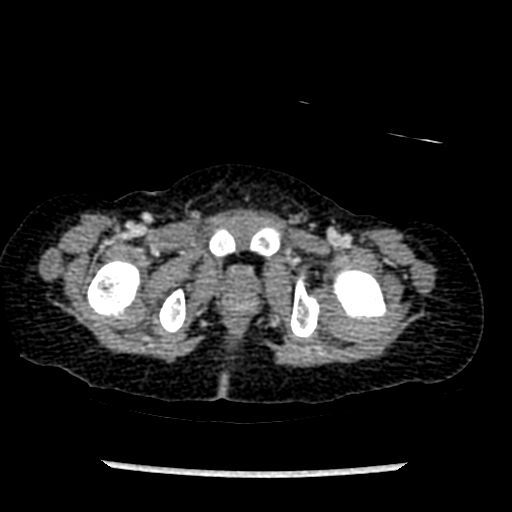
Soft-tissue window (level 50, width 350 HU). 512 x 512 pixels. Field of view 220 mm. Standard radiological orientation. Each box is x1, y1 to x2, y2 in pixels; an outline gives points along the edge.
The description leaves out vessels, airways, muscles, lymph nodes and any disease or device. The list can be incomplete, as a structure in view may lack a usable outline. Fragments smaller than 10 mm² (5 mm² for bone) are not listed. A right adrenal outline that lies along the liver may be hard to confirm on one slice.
Pediatric CT, axial slice, male aged 2, IV and oral contrast given.
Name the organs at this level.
Rectum, prostate, right proximal femur and left proximal femur.
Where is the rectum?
Outline [236, 292, 255, 293, 258, 296, 260, 302, 258, 310, 253, 314, 245, 316, 236, 315, 227, 311, 222, 305, 222, 298, 226, 293].
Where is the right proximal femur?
Outline [112, 260, 128, 262, 136, 267, 139, 275, 138, 287, 134, 298, 123, 310, 114, 314, 100, 315, 91, 308, 87, 299, 87, 289, 95, 273, 103, 265].
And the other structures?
Prostate: x1=229 y1=265 x2=253 y2=289
Left proximal femur: outline [342, 269, 362, 270, 370, 273, 376, 279, 385, 300, 386, 312, 383, 315, 374, 318, 360, 318, 353, 317, 343, 310, 333, 289, 334, 276]
Other bones: outline [177, 290, 181, 290, 183, 293, 185, 315, 182, 324, 175, 331, 169, 331, 162, 325, 159, 315, 164, 302]; x1=210 y1=230 x2=235 y2=255; outline [265, 228, 270, 228, 274, 230, 278, 235, 277, 237, 279, 246, 270, 255, 265, 255, 257, 250, 251, 249, 250, 247, 252, 238, 258, 232]; outline [300, 280, 306, 294, 309, 297, 313, 298, 318, 305, 316, 326, 313, 331, 307, 336, 296, 335, 291, 327, 291, 318, 294, 310, 295, 291, 296, 286]
Skin surface: outline [230, 163, 284, 172, 356, 212, 387, 220, 426, 222, 452, 236, 471, 261, 483, 298, 481, 338, 469, 362, 452, 377, 436, 383, 401, 385, 321, 404, 249, 404, 161, 401, 101, 389, 65, 372, 35, 363, 22, 353, 1, 303, 0, 252, 1, 243, 32, 209, 63, 194, 114, 197, 161, 188, 202, 168]